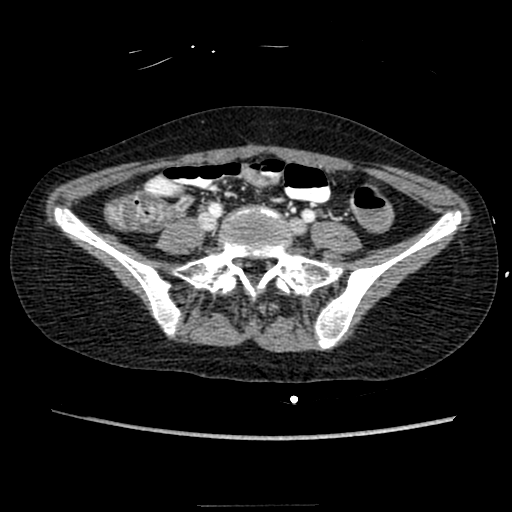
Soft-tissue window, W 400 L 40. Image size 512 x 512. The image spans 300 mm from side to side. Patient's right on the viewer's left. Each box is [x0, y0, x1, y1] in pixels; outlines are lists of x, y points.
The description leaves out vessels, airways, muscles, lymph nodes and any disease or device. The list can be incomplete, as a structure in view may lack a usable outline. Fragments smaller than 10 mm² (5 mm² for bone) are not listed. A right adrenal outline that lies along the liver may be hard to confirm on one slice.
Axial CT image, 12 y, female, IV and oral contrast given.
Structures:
Small intestine: outline 262,158 276,158 323,169 329,178 329,198 324,202 291,198 280,184 264,189 238,177 219,179 210,189 185,184 181,195 175,198 160,197 144,188 149,178 170,166
Large intestine: outline 140,190 170,204 175,203 182,196 188,194 193,198 193,201 185,211 185,215 174,219 155,232 121,231 111,226 103,215 104,204 114,198; [350, 183, 395, 233]
Skeleton: outline 57,208 62,213 64,210 69,211 96,236 133,260 151,267 161,280 169,284 167,296 179,311 173,333 169,334 165,331 163,324 155,317 145,290 133,274 105,250 65,231 56,220 55,211; outline 227,243 245,247 246,255 233,257 231,262 244,273 253,289 253,295 244,285 237,273 232,276 235,280 234,286 224,292 221,287 215,291 211,291 206,287 196,287 177,272 178,268 190,262 195,262 211,255 217,256 221,254; outline 280,245 286,255 293,257 300,256 309,260 325,263 332,268 340,268 341,272 336,279 315,287 308,294 297,293 287,282 285,284 289,291 286,292 277,284 278,275 273,276 263,287 258,287 265,273 279,261 276,255 270,256 263,255 262,253 266,247; [263, 210, 275, 216]; outline 457,211 460,213 460,220 455,225 454,230 398,260 382,272 359,300 343,334 329,347 323,348 319,344 320,337 316,331 318,317 333,300 346,290 349,277 354,271 382,264 398,256 422,238 443,216 448,213 453,216
Outer skin contour: outline 226,106 292,106 342,116 400,142 468,180 491,216 499,258 495,294 475,332 448,357 413,375 390,381 319,380 312,383 253,383 212,379 174,370 128,369 85,357 49,339 26,314 10,272 14,229 22,207 38,181 55,166 73,158 171,120